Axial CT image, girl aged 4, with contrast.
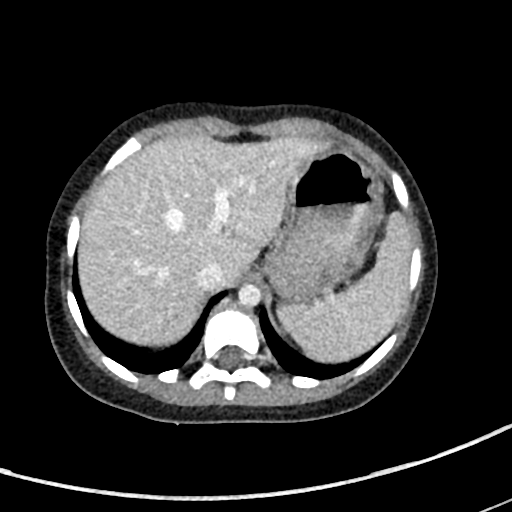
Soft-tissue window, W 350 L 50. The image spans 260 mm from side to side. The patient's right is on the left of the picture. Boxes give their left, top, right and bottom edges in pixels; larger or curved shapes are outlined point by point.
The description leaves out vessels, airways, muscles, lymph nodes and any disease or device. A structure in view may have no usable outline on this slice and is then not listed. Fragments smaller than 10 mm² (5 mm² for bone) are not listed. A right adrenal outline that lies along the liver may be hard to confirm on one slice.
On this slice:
[{"structure": "right lung", "location": ["outline (77, 293) (80, 296) (87, 315) (98, 330) (112, 343) (132, 354) (149, 357) (177, 349) (191, 336) (200, 323) (202, 324) (201, 336) (197, 344) (189, 352) (187, 358) (176, 367) (164, 369) (155, 373) (146, 373) (131, 369) (107, 355) (94, 340) (86, 326)"]},
{"structure": "liver", "location": ["outline (182, 137) (207, 138) (219, 144) (311, 138) (327, 140) (331, 147) (310, 156) (292, 172) (285, 189) (277, 230) (237, 279) (226, 283) (221, 264) (206, 262) (193, 279) (203, 292) (203, 298) (188, 329) (166, 344) (141, 344) (107, 329) (88, 306) (79, 268) (82, 225) (99, 189) (117, 168) (154, 142)"]},
{"structure": "spinal canal", "location": ["left=218, top=345, right=245, bottom=370"]},
{"structure": "left lung", "location": ["outline (263, 312) (278, 337) (292, 350) (308, 361) (326, 367) (349, 364) (354, 365) (339, 375) (325, 378) (297, 375) (286, 370) (273, 354) (262, 331) (260, 315)"]},
{"structure": "stomach", "location": ["outline (332, 148) (357, 158) (381, 179) (384, 190) (382, 220) (357, 272) (322, 297) (288, 301) (272, 288) (264, 271) (264, 261) (266, 256) (285, 246) (296, 224) (296, 213) (288, 192) (292, 176) (307, 160)"]},
{"structure": "left adrenal gland", "location": ["outline (268, 293) (270, 293) (272, 297) (269, 304) (269, 309) (277, 329) (273, 326) (268, 315) (265, 303) (266, 295)"]},
{"structure": "spleen", "location": ["outline (395, 211) (399, 211) (407, 222) (412, 248) (407, 297) (397, 321) (379, 342) (356, 357) (337, 362) (322, 362) (308, 357) (281, 324) (276, 307) (280, 304) (318, 305) (345, 291) (368, 273) (375, 265) (380, 242) (386, 236) (388, 218)"]},
{"structure": "bones", "location": ["left=67, top=217, right=79, bottom=256", "left=67, top=292, right=85, bottom=333", "left=102, top=357, right=137, bottom=381", "outline (132, 138) (135, 139) (140, 145) (140, 147) (112, 168) (106, 169) (106, 166) (113, 155)", "left=158, top=370, right=177, bottom=382", "outline (206, 363) (218, 370) (225, 370) (229, 374) (232, 374) (240, 368) (245, 369) (253, 367) (256, 368) (269, 380) (269, 384) (266, 387) (262, 387) (254, 381) (250, 380) (227, 382) (213, 379) (205, 382) (198, 388) (194, 388) (190, 384) (190, 380)", "left=204, top=310, right=258, bottom=359", "left=224, top=387, right=234, bottom=399", "left=293, top=376, right=318, bottom=388", "outline (393, 335) (395, 336) (395, 340) (392, 346) (383, 357) (364, 372) (356, 374) (358, 369) (372, 354)", "left=392, top=174, right=407, bottom=205", "left=410, top=249, right=420, bottom=288"]},
{"structure": "skin surface", "location": ["outline (190, 101) (247, 105) (311, 103) (337, 108) (377, 131) (402, 158) (415, 179) (427, 205) (437, 244) (437, 283) (433, 304) (423, 333) (406, 364) (378, 395) (357, 409) (326, 419) (290, 423) (161, 422) (92, 397) (69, 377) (60, 363) (48, 333) (44, 306) (46, 239) (60, 194) (80, 163) (120, 123) (155, 106)"]}]